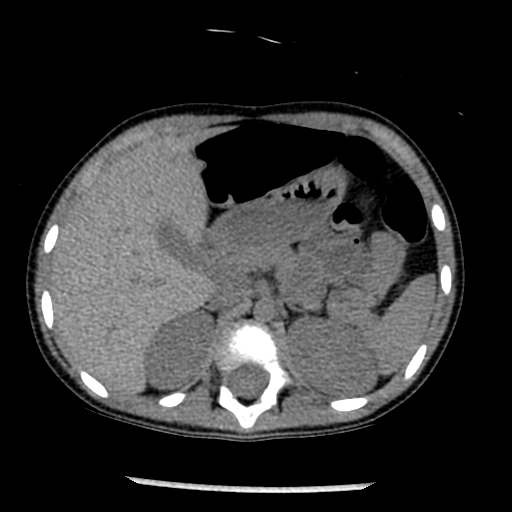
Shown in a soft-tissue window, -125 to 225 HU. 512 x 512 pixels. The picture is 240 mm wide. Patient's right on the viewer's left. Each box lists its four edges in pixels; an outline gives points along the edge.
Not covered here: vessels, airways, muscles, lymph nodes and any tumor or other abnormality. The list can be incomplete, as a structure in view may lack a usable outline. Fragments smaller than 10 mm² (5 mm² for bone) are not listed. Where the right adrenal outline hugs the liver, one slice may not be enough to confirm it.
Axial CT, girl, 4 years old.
Outlined structures:
Spinal canal: left=227, top=363, right=268, bottom=398
Liver: outline (221, 126) (231, 126) (197, 139) (190, 149) (191, 157) (199, 162) (196, 175) (207, 207) (205, 220) (195, 236) (192, 237) (169, 212) (155, 220) (153, 229) (157, 246) (175, 263) (211, 282) (215, 291) (195, 307) (168, 317) (152, 331) (141, 349) (143, 389) (132, 395) (116, 393) (75, 360) (58, 333) (52, 302) (51, 264) (64, 219) (84, 189) (125, 152) (170, 134); 58.8 cm²
Gallbladder: outline (165, 215) (171, 215) (177, 220) (198, 250) (204, 262) (204, 266) (201, 271) (194, 271) (183, 265) (169, 255) (158, 243) (155, 235) (156, 224) (158, 220); 3.4 cm²
Spleen: outline (431, 273) (435, 275) (435, 291) (425, 334) (416, 350) (401, 366) (388, 374) (382, 374) (376, 350) (366, 332) (413, 281); 8.5 cm²
Stomach: outline (330, 165) (340, 166) (376, 192) (379, 202) (374, 211) (344, 196) (317, 227) (300, 239) (256, 249) (221, 250) (216, 247) (210, 229) (219, 216) (238, 206) (267, 198); 15.8 cm²
Pancreas: left=225, top=245, right=293, bottom=273; 2.7 cm²
Duodenum: left=196, top=229, right=217, bottom=257
Small intestine: outline (346, 200) (363, 208) (368, 232) (382, 230) (390, 233) (399, 240) (405, 253) (398, 279) (375, 308) (377, 319) (363, 329) (332, 315) (322, 305) (308, 309) (289, 303) (275, 279) (276, 270) (295, 257) (299, 243) (314, 233); 22.1 cm²
Large intestine: outline (254, 122) (289, 123) (370, 138) (385, 152) (389, 162) (387, 172) (377, 180) (366, 179) (341, 161) (332, 160) (265, 196) (211, 207) (199, 174) (201, 161) (192, 152) (194, 145) (236, 126); left=380, top=177, right=428, bottom=245; 28.3 cm²
Right kidney: outline (195, 310) (204, 310) (213, 318) (213, 334) (205, 360) (184, 386) (164, 391) (153, 388) (147, 382) (144, 372) (143, 358) (146, 344) (166, 322); 9.2 cm²
Left kidney: outline (308, 314) (340, 320) (368, 342) (377, 363) (377, 380) (371, 390) (353, 397) (330, 395) (314, 389) (298, 374) (288, 350) (287, 332) (293, 321); 12.7 cm²
Bones: left=41, top=292, right=53, bottom=326; left=44, top=226, right=57, bottom=251; left=81, top=372, right=107, bottom=396; left=160, top=393, right=184, bottom=406; outline (246, 325) (259, 328) (270, 337) (275, 347) (275, 361) (283, 372) (282, 377) (285, 380) (275, 394) (275, 403) (262, 411) (249, 427) (243, 427) (235, 414) (220, 403) (221, 389) (224, 387) (244, 407) (259, 404) (264, 391) (270, 383) (270, 373) (263, 363) (250, 357) (243, 357) (237, 351) (232, 351) (230, 344) (233, 342) (233, 337) (238, 330); left=332, top=398, right=366, bottom=410; left=405, top=345, right=425, bottom=378; left=432, top=205, right=444, bottom=229; left=441, top=266, right=450, bottom=293
Skin surface: outline (304, 100) (353, 104) (394, 123) (421, 149) (449, 197) (461, 236) (465, 281) (457, 321) (429, 376) (412, 395) (380, 419) (352, 431) (315, 437) (265, 441) (185, 437) (118, 421) (89, 407) (48, 366) (34, 337) (26, 303) (26, 264) (30, 242) (38, 219) (56, 187) (105, 134) (127, 118) (146, 110) (186, 102) (263, 107)